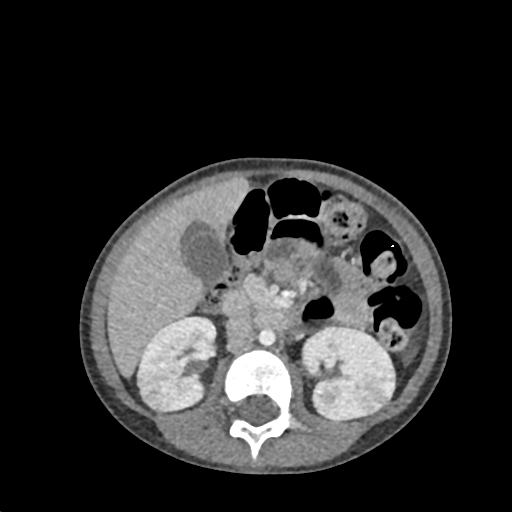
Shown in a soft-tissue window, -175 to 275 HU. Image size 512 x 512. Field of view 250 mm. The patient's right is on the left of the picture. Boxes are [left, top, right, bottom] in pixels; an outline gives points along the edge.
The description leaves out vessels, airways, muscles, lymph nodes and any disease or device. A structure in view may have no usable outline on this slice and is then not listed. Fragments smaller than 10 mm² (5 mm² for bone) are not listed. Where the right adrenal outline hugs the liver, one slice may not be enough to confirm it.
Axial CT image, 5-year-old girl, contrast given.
Outlined structures:
Spinal canal: [240, 396, 274, 424]
Liver: outline 238,178 245,179 247,186 224,233 211,221 196,217 190,219 177,236 179,262 201,285 195,307 159,328 143,347 131,375 124,377 114,360 107,331 109,296 124,256 141,232 167,208 198,190
Gallbladder: [178, 220, 228, 282]
Pancreas: outline 249,273 256,274 263,279 269,295 276,303 275,306 260,308 253,303 243,287 244,280
Duodenum: [222, 288, 249, 315]; [254, 310, 292, 329]
Small intestine: outline 288,175 306,178 319,188 319,224 326,252 359,271 368,319 365,328 330,324 306,334 291,330 293,312 300,308 318,282 310,277 299,277 280,283 264,265 273,221 267,186 271,181
Large intestine: outline 252,186 262,187 268,199 270,225 265,250 259,263 246,272 242,281 223,293 219,310 216,313 205,312 199,307 200,296 206,287 223,281 228,275 231,265 230,222 243,196; [320, 188, 367, 246]; outline 375,228 390,231 402,244 409,261 409,270 403,279 417,290 422,301 421,317 412,329 407,344 397,352 388,350 377,337 365,299 359,245 363,235
Right kidney: outline 190,317 209,320 216,333 207,347 190,347 176,358 183,368 181,375 198,379 203,385 203,394 198,401 187,407 169,411 153,409 143,400 138,389 137,376 141,357 151,339 160,330
Left kidney: outline 327,327 346,327 364,332 389,357 395,376 394,389 387,403 377,411 352,419 335,420 323,416 314,406 315,385 342,375 339,369 341,359 323,360 318,365 320,374 317,376 310,374 302,362 304,342
Bones: outline 254,350 269,352 284,365 291,386 288,413 303,426 302,429 286,427 278,436 266,438 254,458 248,442 242,437 234,437 230,434 232,424 236,420 242,420 258,427 276,419 281,413 281,408 266,393 251,393 232,401 225,390 226,376 233,362
Skin surface: outline 246,157 315,160 340,166 369,179 396,197 418,219 431,238 445,270 451,301 451,339 443,371 433,391 411,420 390,438 349,461 326,469 305,473 236,473 195,465 168,455 135,436 109,412 84,367 80,349 82,297 90,272 109,238 132,212 175,180 210,164